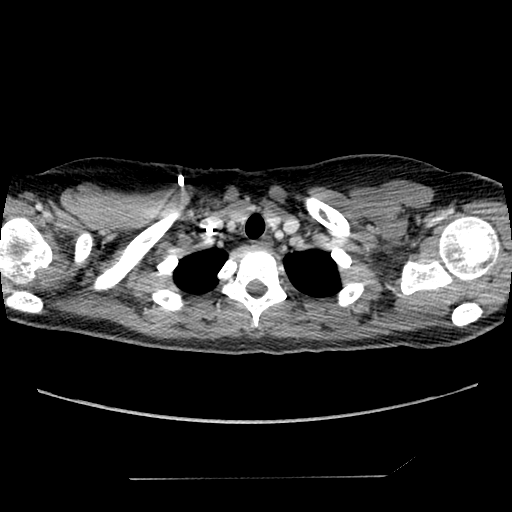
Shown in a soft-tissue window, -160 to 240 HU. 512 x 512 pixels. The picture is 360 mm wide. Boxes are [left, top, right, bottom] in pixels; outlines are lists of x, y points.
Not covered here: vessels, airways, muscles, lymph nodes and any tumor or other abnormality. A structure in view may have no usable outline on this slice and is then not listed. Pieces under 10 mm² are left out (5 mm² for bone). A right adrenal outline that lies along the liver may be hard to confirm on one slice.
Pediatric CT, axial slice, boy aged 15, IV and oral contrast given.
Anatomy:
Right lung: [174, 248, 226, 293]
Esophagus: outline 264,237 271,238 272,244 269,247 255,247 251,250 243,250 245,244 249,242 258,242
Spinal canal: [246, 279, 266, 297]
Left lung: [284, 250, 339, 295]
Bones: [0, 218, 51, 281]; [7, 292, 41, 311]; [76, 234, 91, 261]; outline 170,215 173,216 173,219 162,236 119,281 107,288 98,288 96,286 99,277 115,265 134,238 160,221 165,216; [153, 290, 180, 310]; [158, 254, 177, 274]; outline 254,252 266,252 273,258 279,285 285,294 284,299 268,306 262,311 256,324 253,321 251,312 241,302 231,298 223,290 236,277 237,273 234,272 229,278 220,277 218,274 229,260 234,261 238,265 247,255 with a hole 255,278 262,281 268,288 268,291 260,298 253,298 245,291 248,282; outline 311,198 315,198 338,211 347,222 348,233 346,235 334,235 327,227 319,222 310,213 308,209 308,201; [332, 248, 351, 267]; [340, 283, 362, 305]; [401, 261, 451, 293]; outline 460,218 478,218 487,223 497,239 495,262 484,273 471,279 463,279 452,273 446,267 440,254 440,239 444,230; [452, 304, 481, 325]
Skin surface: outline 354,154 404,156 452,172 480,174 498,184 510,215 511,278 510,296 503,316 494,328 464,343 431,349 398,346 351,351 227,354 146,347 32,327 12,319 6,309 0,282 1,215 10,186 21,174 42,172 73,160 95,157 190,168 262,170